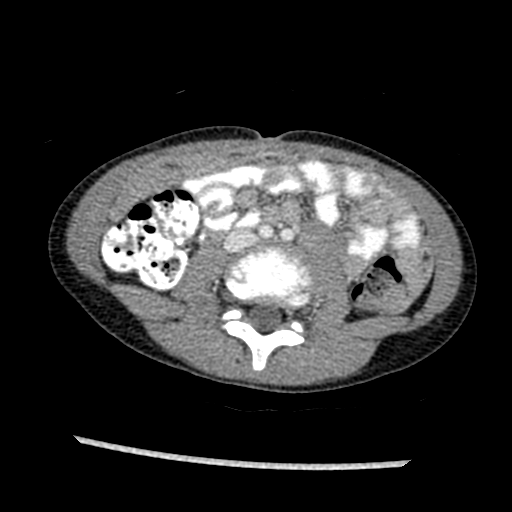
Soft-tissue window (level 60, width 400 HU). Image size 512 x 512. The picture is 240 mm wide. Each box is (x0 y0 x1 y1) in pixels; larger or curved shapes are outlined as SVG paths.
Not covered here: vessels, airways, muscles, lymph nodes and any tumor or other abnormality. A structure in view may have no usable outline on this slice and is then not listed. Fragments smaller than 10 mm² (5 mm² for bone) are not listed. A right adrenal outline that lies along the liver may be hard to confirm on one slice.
Axial CT, boy aged 5.
On this slice:
Large intestine: outline M163 181L178 184L197 198L201 209V228L195 245L185 256V266L175 285L167 291H156L149 288L137 273L121 274L112 270L102 257L101 239L105 228L132 199Z; outline M383 253H396L404 258L430 260L432 261L431 273L407 309L391 315L361 317L356 313L353 305L354 284L369 265Z
Small intestine: outline M288 158L356 166L387 179L416 208L429 235L433 255L427 259L383 251L351 279L344 271L348 237L317 218H304L285 226L262 222L254 227L232 228L225 232L219 247L209 252L203 250L200 247L202 208L197 196L182 183L224 166Z
Skeleton: outline M231 310L239 311L241 315L237 319L249 324L262 336L269 335L281 329L294 331L295 330L291 325L293 322H297L301 326L302 330L300 332L297 331L296 333L303 338V341L292 346H276L268 354L263 368L256 370L253 368L252 351L250 347L240 337L228 333L224 327L229 320L224 319L223 316Z; outline M257 247L283 248L302 259L306 266L307 282L310 288L306 301L294 305L285 298L275 295H257L244 299L234 295L225 281L226 265Z
Outer skin contour: outline M208 126H239L265 134L297 130L333 134L385 154L430 183L461 220L475 256L473 300L454 334L437 350L413 365L364 383L316 393H276L219 383L176 369L131 349L104 330L67 293L53 271L48 241L58 208L82 179L107 161L160 138Z